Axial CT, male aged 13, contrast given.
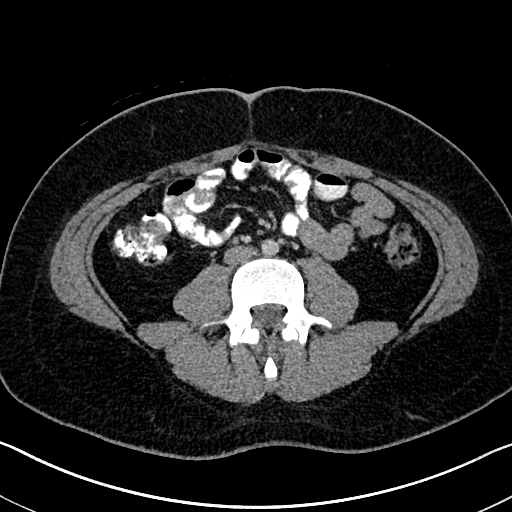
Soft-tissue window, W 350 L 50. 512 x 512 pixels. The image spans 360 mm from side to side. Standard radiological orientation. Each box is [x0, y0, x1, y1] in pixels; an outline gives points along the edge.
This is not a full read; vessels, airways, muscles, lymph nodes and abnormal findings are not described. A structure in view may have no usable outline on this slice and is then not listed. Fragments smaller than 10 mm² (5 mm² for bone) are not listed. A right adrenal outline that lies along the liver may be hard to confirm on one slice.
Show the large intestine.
Outline 150,210 161,212 173,225 166,242 167,255 164,261 157,267 145,267 134,256 122,259 114,255 111,249 111,240 114,233 121,227 137,222 144,212; outline 399,220 409,222 412,225 414,233 422,248 420,259 414,265 405,269 396,269 391,266 383,253 383,247 387,238 388,229 391,224.
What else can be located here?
Small intestine: outline 216,166 224,169 225,178 215,191 215,203 206,211 201,212 199,217 211,229 218,231 235,214 239,213 242,219 222,246 207,247 179,236 174,223 162,209 161,202 166,186 173,180; outline 248,146 278,152 303,167 311,176 322,172 342,176 350,189 357,182 373,185 395,205 386,231 368,240 355,240 341,261 333,262 316,255 299,239 285,235 280,228 283,214 293,208 292,195 286,187 259,167 250,171 246,182 237,181 230,175 235,157 with a hole 349,189 352,197 360,203 351,211 346,223 339,222 327,232 310,216 307,195 329,203
Skeleton: outline 262,259 282,260 292,265 303,282 304,309 311,316 323,318 330,326 314,321 307,329 304,342 301,343 298,338 286,340 282,331 287,326 283,320 288,311 287,307 281,303 264,302 249,308 252,319 249,325 258,331 257,341 231,344 230,328 225,321 233,309 234,276 245,264; [264, 358, 276, 377]
Outer skin contour: outline 277,86 341,88 398,106 454,143 491,183 511,212 511,391 448,427 386,449 338,453 274,445 198,461 159,457 118,447 58,425 20,404 0,381 1,257 22,207 50,165 92,127 145,100 198,88 250,92